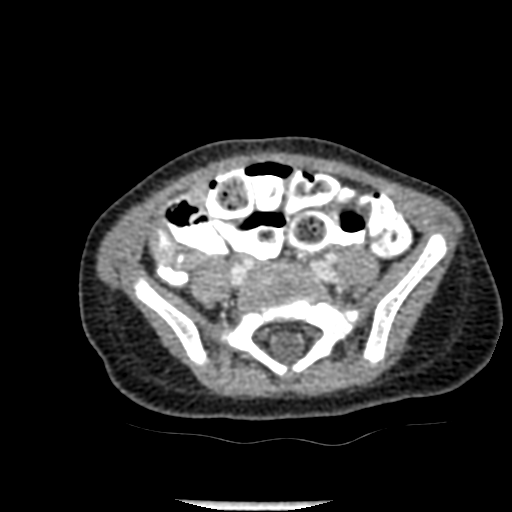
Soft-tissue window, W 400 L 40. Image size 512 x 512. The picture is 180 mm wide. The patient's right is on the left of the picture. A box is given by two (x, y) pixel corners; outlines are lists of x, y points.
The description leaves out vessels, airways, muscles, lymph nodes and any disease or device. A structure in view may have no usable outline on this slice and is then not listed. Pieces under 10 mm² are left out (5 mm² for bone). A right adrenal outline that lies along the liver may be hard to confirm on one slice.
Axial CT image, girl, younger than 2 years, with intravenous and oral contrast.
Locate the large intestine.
Outline (160, 228) (162, 228) (170, 236) (179, 248) (180, 257) (177, 267) (189, 276) (187, 281) (181, 285) (173, 285) (162, 280) (156, 272) (155, 258) (148, 242) (154, 238); outline (259, 160) (297, 164) (373, 184) (391, 199) (401, 213) (410, 232) (409, 243) (403, 250) (383, 258) (362, 243) (330, 242) (309, 250) (285, 245) (275, 256) (265, 259) (238, 243) (225, 251) (209, 253) (190, 247) (174, 236) (163, 214) (169, 200).
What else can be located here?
- Bones: outline (141, 280) (145, 281) (160, 297) (191, 320) (197, 330) (201, 347) (205, 353) (205, 359) (203, 362) (198, 363) (192, 360) (187, 354) (181, 340) (173, 328) (154, 309) (137, 296) (135, 287); outline (298, 301) (306, 301) (311, 306) (322, 302) (342, 313) (353, 310) (357, 312) (357, 317) (350, 323) (352, 327) (343, 337) (334, 342) (329, 352) (300, 371) (295, 371) (294, 365) (304, 358) (324, 335) (324, 331) (319, 326) (310, 323) (305, 318) (276, 315) (265, 320) (252, 332) (252, 342) (270, 358) (286, 367) (282, 374) (275, 372) (249, 351) (234, 347) (225, 337) (242, 322) (244, 316) (250, 313) (263, 315) (270, 310); outline (436, 234) (440, 235) (444, 240) (445, 253) (403, 299) (390, 324) (383, 356) (376, 362) (372, 362) (364, 356) (364, 353) (372, 330) (376, 308) (379, 302) (409, 272) (423, 253) (430, 238)
- Skin surface: outline (284, 136) (319, 138) (356, 150) (434, 185) (464, 209) (493, 275) (501, 311) (491, 352) (470, 379) (456, 388) (428, 397) (342, 415) (271, 421) (169, 416) (137, 404) (116, 387) (86, 335) (79, 310) (80, 261) (88, 235) (98, 218) (143, 178) (183, 153) (223, 140)